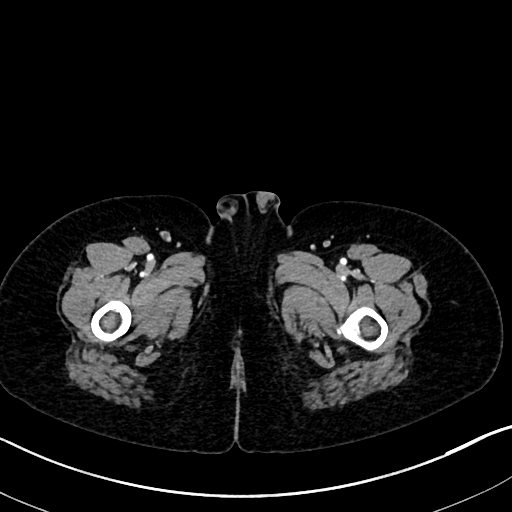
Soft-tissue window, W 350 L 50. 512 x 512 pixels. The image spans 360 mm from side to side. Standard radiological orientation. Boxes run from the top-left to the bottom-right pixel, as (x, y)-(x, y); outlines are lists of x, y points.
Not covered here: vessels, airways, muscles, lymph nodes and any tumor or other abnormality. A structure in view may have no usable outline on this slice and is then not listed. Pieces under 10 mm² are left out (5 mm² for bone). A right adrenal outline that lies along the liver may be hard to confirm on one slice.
Pediatric CT, axial slice, boy, 13 years old, contrast given.
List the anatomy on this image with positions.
Gonad (testis) at (256, 191)-(273, 208). Bones: (91, 300)-(131, 341); (338, 307)-(387, 349). Skin surface at outline (256, 190) (271, 193) (286, 218) (322, 202) (352, 200) (414, 212) (454, 236) (481, 267) (499, 305) (503, 342) (499, 361) (489, 380) (457, 405) (409, 427) (367, 441) (309, 453) (254, 453) (234, 448) (217, 455) (158, 451) (93, 435) (38, 413) (0, 386) (1, 278) (26, 246) (50, 224) (73, 210) (119, 196) (176, 196) (211, 214) (226, 196).